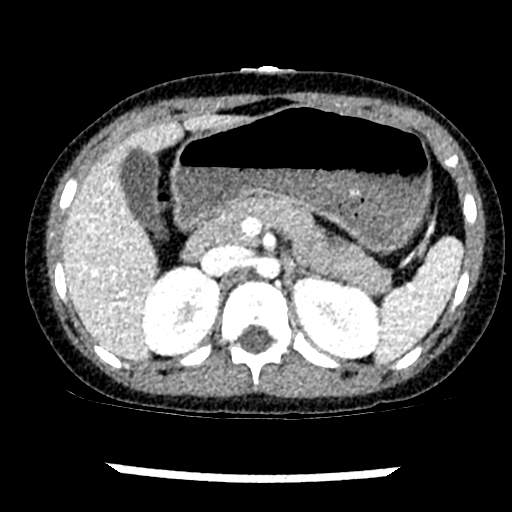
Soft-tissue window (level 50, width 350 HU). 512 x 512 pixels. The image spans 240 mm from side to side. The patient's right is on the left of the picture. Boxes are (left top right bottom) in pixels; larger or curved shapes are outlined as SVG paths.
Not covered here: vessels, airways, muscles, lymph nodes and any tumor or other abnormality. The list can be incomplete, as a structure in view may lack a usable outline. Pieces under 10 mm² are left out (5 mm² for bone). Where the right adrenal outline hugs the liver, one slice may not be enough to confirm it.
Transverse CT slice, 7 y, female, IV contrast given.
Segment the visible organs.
Liver: outline M205 115L245 117L216 127L193 132L187 130L181 139L158 152L142 145H129L119 160L117 186L123 205L151 244L159 271L147 293L140 322L141 338L149 355L140 361L116 355L90 334L72 300L65 259L70 212L91 168L108 149L144 127L175 121L182 123Z. Gallbladder at outline M133 146L148 150L157 159L156 201L158 210L167 224L168 236L166 238H159L151 230L139 224L131 216L124 203L119 184V167L125 151Z. Right kidney at outline M183 267L196 268L218 287L219 302L215 319L206 335L193 348L178 354L158 353L148 346L144 338L143 322L147 301L153 287L164 274Z. The large intestine is at (157 178 172 212). Stomach: outline M292 104L364 116L407 128L421 136L429 161V199L423 221L409 241L391 253L379 255L333 221L266 191L252 193L232 203L187 233L177 227L171 173L180 146L191 138Z. Duodenum at outline M212 219L213 223L211 228L215 237V243L204 248L205 253L198 261L194 263L183 261L180 258V251L188 238L197 229Z. The pancreas is at outline M255 196H272L308 211L326 236L328 251L332 256L356 252L370 257L384 269H392L388 289L374 296L352 283L302 266L297 262L286 235L257 217L248 216L241 222V229L259 240L257 247L222 243L214 231L217 217L237 202Z. Spinal canal at (246 329 266 350). Left kidney: outline M301 279L335 282L360 291L370 298L377 312L378 323L375 345L369 354L358 358L335 355L324 350L312 339L300 320L295 301L294 286Z. The small intestine is at outline M326 230L359 246L362 250H350L338 254H333L330 251V242Z. The spleen is at outline M445 235L457 238L464 253L457 281L442 313L411 348L388 362L377 363L374 358L380 333L382 302L391 290L412 280L432 244Z. Bones: (54 264 66 298); (60 180 76 208); (94 346 121 367); (181 346 209 365); outline M249 282H263L279 290L287 306V324L291 330L290 340L286 350L280 355V360L277 363H265L260 368L257 383L254 382L251 369L247 364L232 361L231 349L238 345L246 352L256 355L270 348L278 340L265 326L256 323L248 324L232 340L222 335L223 312L231 293Z; outline M299 332L303 335L304 339L313 348L333 360L337 365L335 367H324L314 364L306 359L293 346L294 338Z; (395 347 421 368); (445 155 457 166); (452 273 468 308); (463 195 476 222). The skin surface is at outline M254 67L349 73L407 90L443 114L468 140L483 162L497 193L507 239L506 266L499 296L487 326L470 352L446 378L424 393L362 410L322 415L247 417L156 409L121 402L95 391L70 371L44 335L26 287V236L37 194L61 152L107 110L141 90L177 78Z.